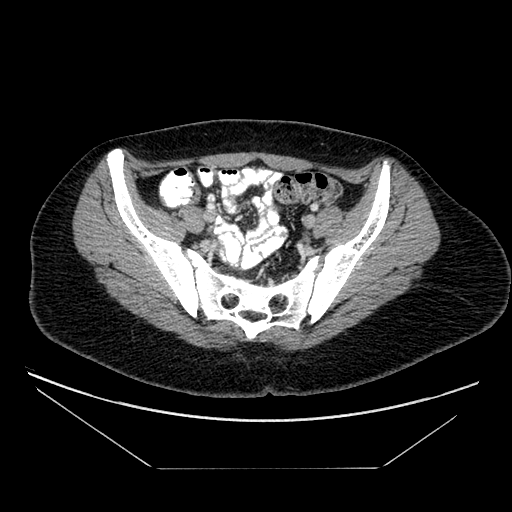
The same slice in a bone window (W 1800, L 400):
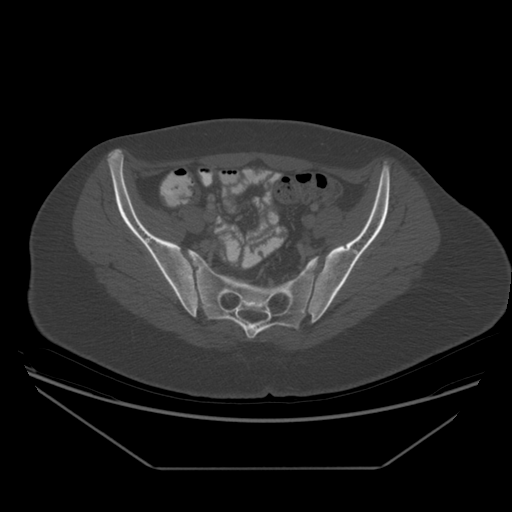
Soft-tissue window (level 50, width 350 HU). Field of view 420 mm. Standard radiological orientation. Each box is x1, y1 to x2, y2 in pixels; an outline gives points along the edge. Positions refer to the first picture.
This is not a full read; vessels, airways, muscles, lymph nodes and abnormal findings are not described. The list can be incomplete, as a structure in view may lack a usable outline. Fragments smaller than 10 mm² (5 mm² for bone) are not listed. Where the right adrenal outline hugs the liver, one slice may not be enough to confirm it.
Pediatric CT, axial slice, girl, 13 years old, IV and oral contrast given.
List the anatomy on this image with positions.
The small intestine is at outline [198, 166, 218, 169, 262, 166, 282, 172, 273, 183, 271, 197, 279, 220, 288, 232, 285, 242, 245, 269, 235, 269, 222, 262, 218, 238, 213, 233, 216, 216, 220, 215, 226, 222, 234, 223, 242, 234, 251, 230, 258, 222, 258, 212, 251, 198, 263, 196, 264, 187, 260, 184, 250, 186, 237, 200, 239, 214, 230, 215, 222, 206, 220, 182, 217, 180, 209, 187, 204, 186, 196, 172]. The large intestine is at x1=158 y1=165 x2=199 y2=208; x1=273 y1=171 x2=343 y2=204. Bones: outline [116, 149, 123, 155, 124, 181, 133, 208, 149, 232, 176, 243, 190, 263, 189, 249, 217, 274, 262, 288, 276, 287, 295, 278, 317, 256, 317, 266, 312, 271, 313, 281, 316, 281, 326, 255, 337, 245, 353, 239, 364, 226, 384, 162, 389, 167, 390, 178, 387, 215, 379, 233, 318, 319, 312, 322, 311, 314, 306, 311, 297, 328, 275, 324, 249, 338, 242, 327, 230, 319, 209, 319, 199, 298, 195, 317, 184, 308, 148, 251, 119, 214, 107, 160, 108, 154] with a hole [229, 292, 236, 294, 240, 302, 227, 310, 219, 299] with a hole [277, 293, 285, 294, 289, 303, 283, 312, 273, 315, 267, 302] with a hole [250, 308, 268, 316, 252, 323, 238, 315, 240, 310]. Skin surface: outline [232, 118, 318, 124, 376, 138, 404, 151, 449, 195, 489, 227, 510, 260, 510, 292, 500, 317, 478, 335, 395, 373, 350, 389, 312, 395, 205, 397, 161, 389, 121, 375, 47, 338, 34, 322, 28, 304, 30, 235, 40, 208, 65, 174, 87, 152, 108, 140, 192, 122].